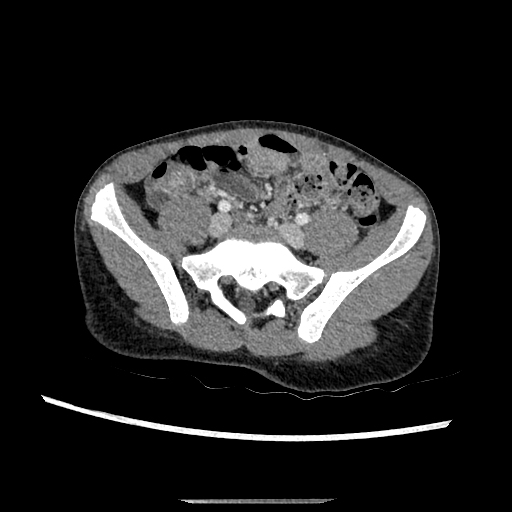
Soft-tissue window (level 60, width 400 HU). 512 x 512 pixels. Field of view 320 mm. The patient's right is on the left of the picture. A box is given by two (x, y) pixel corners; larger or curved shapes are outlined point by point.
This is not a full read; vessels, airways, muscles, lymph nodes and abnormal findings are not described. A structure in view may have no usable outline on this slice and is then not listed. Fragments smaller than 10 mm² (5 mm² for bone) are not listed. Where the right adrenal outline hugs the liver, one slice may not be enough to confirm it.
Axial CT image, boy aged 10, IV contrast given.
On this slice:
- Small intestine: outline (266, 132) (278, 134) (327, 159) (315, 169) (283, 174) (274, 182) (266, 181) (263, 184) (266, 196) (260, 202) (246, 201) (221, 187) (216, 189) (217, 196) (211, 202) (195, 193) (176, 196) (158, 210) (146, 202) (145, 178) (161, 160) (181, 146) (238, 144)
- Large intestine: outline (331, 159) (353, 162) (372, 177) (380, 201) (371, 214) (357, 217) (348, 205) (318, 201) (309, 209) (297, 209) (293, 217) (286, 221) (262, 217) (262, 210) (274, 195) (277, 180) (284, 175) (317, 170)
- Bones: outline (110, 183) (113, 185) (116, 201) (123, 218) (130, 229) (145, 244) (169, 260) (187, 303) (188, 315) (184, 322) (174, 323) (171, 320) (164, 295) (142, 257) (117, 234) (91, 218) (91, 207) (96, 194); outline (227, 239) (254, 244) (279, 243) (301, 263) (322, 270) (322, 280) (299, 299) (292, 299) (288, 297) (286, 288) (275, 281) (270, 280) (252, 290) (240, 285) (231, 275) (221, 275) (217, 279) (217, 286) (223, 297) (246, 319) (239, 323) (213, 301) (208, 290) (198, 287) (182, 266) (183, 258) (204, 254); (266, 300)-(284, 316); outline (410, 205) (419, 208) (426, 217) (423, 229) (414, 244) (403, 254) (363, 279) (335, 309) (323, 327) (321, 335) (315, 341) (308, 342) (302, 339) (298, 335) (301, 314) (319, 296) (330, 276) (338, 271) (353, 271) (362, 268) (382, 254) (396, 237)
- Skin surface: outline (234, 120) (293, 123) (327, 132) (391, 167) (425, 194) (437, 221) (439, 271) (431, 343) (423, 360) (409, 374) (392, 382) (348, 391) (304, 393) (281, 387) (242, 367) (128, 357) (107, 348) (93, 335) (85, 316) (74, 250) (74, 218) (86, 184) (104, 162) (126, 148) (167, 134)